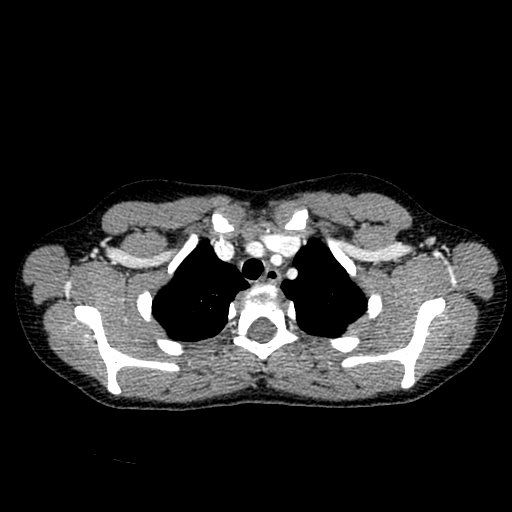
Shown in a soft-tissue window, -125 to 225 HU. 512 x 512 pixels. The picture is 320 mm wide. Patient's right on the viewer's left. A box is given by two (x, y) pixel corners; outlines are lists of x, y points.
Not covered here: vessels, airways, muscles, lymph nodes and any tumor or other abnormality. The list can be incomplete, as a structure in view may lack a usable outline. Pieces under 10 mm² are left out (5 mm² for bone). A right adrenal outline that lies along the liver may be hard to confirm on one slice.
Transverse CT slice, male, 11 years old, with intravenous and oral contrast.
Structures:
[{"structure": "spinal canal", "location": ["outline (260, 319) (270, 322) (275, 329) (274, 335) (265, 341) (258, 341) (253, 339) (249, 335) (252, 325)"]},
{"structure": "right lung", "location": ["outline (203, 241) (208, 243) (219, 260) (237, 270) (246, 286) (233, 296) (227, 306) (225, 322) (216, 333) (201, 339) (176, 339) (156, 318) (154, 302) (170, 284) (181, 264)"]},
{"structure": "left lung", "location": ["outline (311, 240) (320, 242) (328, 250) (365, 300) (362, 312) (334, 336) (310, 333) (302, 328) (294, 301) (282, 288) (285, 281) (298, 277) (299, 271) (294, 260)"]},
{"structure": "esophagus", "location": ["outline (269, 266) (275, 267) (280, 272) (281, 279) (278, 283) (270, 283) (264, 279) (264, 272) (266, 268)"]},
{"structure": "bones", "location": ["outline (77, 306) (90, 306) (99, 312) (104, 335) (110, 347) (137, 360) (172, 363) (178, 368) (176, 370) (162, 370) (145, 366) (122, 366) (115, 375) (115, 380) (120, 391) (118, 393) (110, 391) (108, 389) (106, 365) (100, 355) (97, 340) (94, 337) (94, 331) (86, 323) (76, 317) (74, 309)", "outline (145, 292) (148, 292) (151, 297) (150, 316) (148, 320) (146, 320) (141, 315) (137, 306) (137, 300) (139, 296)", "outline (159, 339) (165, 339) (176, 342) (179, 344) (181, 352) (177, 355) (168, 354) (159, 346)", "outline (192, 235) (195, 235) (197, 238) (194, 247) (170, 273) (168, 272) (169, 264)", "outline (215, 213) (220, 214) (222, 217) (225, 218) (233, 229) (228, 232) (216, 231) (214, 229) (212, 221) (212, 216)", "(228, 303)-(235, 318)", "outline (247, 300) (252, 302) (259, 301) (262, 304) (272, 302) (283, 313) (285, 328) (296, 338) (291, 342) (282, 344) (264, 358) (261, 358) (244, 347) (235, 344) (234, 338) (240, 335) (238, 332) (238, 322) with a hole (261, 315) (268, 317) (278, 329) (276, 335) (267, 343) (263, 344) (250, 341) (244, 336) (251, 322)", "(247, 285)-(275, 297)", "outline (303, 209) (307, 212) (305, 226) (299, 230) (286, 229) (285, 225) (292, 218) (292, 216) (297, 211)", "(288, 302)-(294, 318)", "outline (330, 240) (353, 263) (356, 269) (354, 275) (349, 273) (335, 257) (328, 244)", "outline (342, 337) (355, 337) (357, 338) (358, 342) (352, 349) (344, 352) (334, 347) (331, 341)", "outline (437, 298) (441, 298) (444, 301) (444, 309) (429, 323) (427, 330) (428, 334) (425, 337) (422, 349) (415, 360) (413, 370) (414, 381) (410, 386) (403, 387) (401, 384) (405, 368) (399, 360) (384, 359) (367, 361) (352, 366) (342, 365) (344, 360) (354, 356) (378, 356) (404, 348) (410, 342) (414, 334) (415, 322) (420, 306) (428, 300)", "outline (372, 295) (379, 296) (381, 302) (381, 309) (374, 317) (370, 317) (368, 311) (368, 301)"]},
{"structure": "skin surface", "location": ["outline (345, 172) (386, 180) (435, 216) (473, 232) (492, 248) (507, 276) (509, 296) (492, 338) (463, 370) (427, 395) (406, 403) (370, 407) (242, 403) (186, 411) (120, 409) (94, 400) (62, 378) (38, 357) (29, 344) (18, 318) (14, 296) (16, 274) (22, 258) (41, 237) (83, 216) (124, 184) (161, 178) (263, 189)"]}]